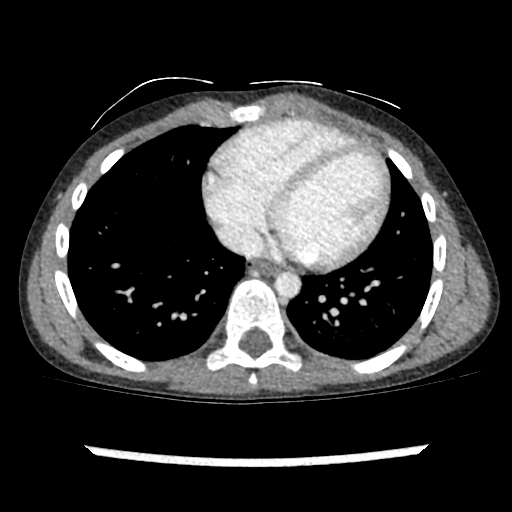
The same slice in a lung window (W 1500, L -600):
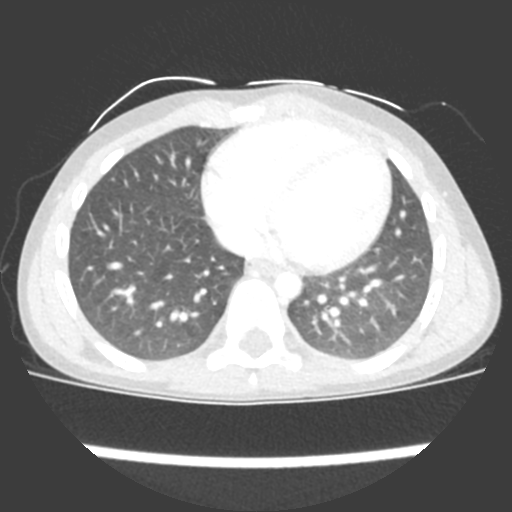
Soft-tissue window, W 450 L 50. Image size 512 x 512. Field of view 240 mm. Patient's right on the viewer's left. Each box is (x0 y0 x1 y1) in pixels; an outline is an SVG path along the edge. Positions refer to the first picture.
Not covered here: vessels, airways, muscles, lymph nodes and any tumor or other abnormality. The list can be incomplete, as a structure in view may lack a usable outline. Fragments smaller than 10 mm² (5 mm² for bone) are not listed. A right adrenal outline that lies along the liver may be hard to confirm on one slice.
CT, axial slice, 5 y, female, with intravenous contrast.
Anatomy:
Right lung: outline M186 126L227 131L210 150L199 178L201 218L224 250L242 258L243 272L233 282L221 316L200 344L179 355L145 359L111 343L81 309L68 269L70 231L88 193L117 162L147 142Z with a hole M112 261H119L122 267L110 270L107 265Z with a hole M131 283L136 286L132 306L120 296L109 297L115 287H126Z with a hole M201 287L207 291L196 303L193 294Z with a hole M158 299L165 303L161 308L151 310L149 305Z with a hole M176 307L200 314L185 322H171L169 314Z
Heart: outline M288 116L328 124L369 144L383 155L390 179L387 213L370 243L354 259L325 273L294 271L267 259L236 253L220 241L204 208L202 176L218 147L252 124Z
Vertebral canal: outline M251 328L263 329L268 335L269 346L267 350L261 355H249L245 353L240 347L241 335L245 330Z
Esophagus: outline M249 260H258L272 264L279 270V273L275 277L251 275L246 272V263Z
Left lung: outline M306 280L310 282L317 280V283L326 290L331 287V281H335L333 287L340 292L336 298L337 302L335 304H329L326 293L324 291L318 293L314 297L315 301L321 306V310L318 314L315 313L311 317L310 323L320 336L322 332L318 323L322 320L332 332L327 339L335 342L336 337L338 336L346 344L344 348L337 350L335 347H332L329 350H326L315 347L302 336L298 328L292 322L288 314V307L290 303L302 293L307 283Z; outline M391 166L409 185L423 211L431 243L427 292L419 312L398 337L370 355L358 356L352 352V342L341 329L342 308L351 303L368 308V295L375 291L385 308L394 317L396 315V305L378 290L384 286L379 277L369 278L359 290H346L351 266L378 239L390 212Z with a hole M373 263L378 267L367 276L354 272L360 265L365 267Z
Bone: (55 224 68 257); outline M56 271L64 273L69 281L76 302L75 316H72L67 310L57 290L55 285Z; (71 183 86 209); outline M97 343L108 345L139 361L143 364L144 370L130 371L116 365L97 348Z; (100 149 123 173); outline M254 279L263 282L273 292L283 323L281 338L283 347L289 354L296 356L301 364L295 371L278 363H271L264 367L229 363L213 370L207 365L210 355L221 350L226 344L228 312L237 287L245 281Z with a hole M254 325L265 330L273 343L270 350L255 360L237 346L243 332Z; (230 105 262 121); outline M401 345L405 346V349L402 353L388 366L379 371L371 373H360L354 368L355 364L374 358Z; (389 150 412 178); outline M439 279L442 282V292L440 295V299L431 319L423 328L421 326L422 322L420 319L421 312L432 284Z; (421 192 435 221); (434 235 446 271)
Body surface (skin): outline M289 81L320 84L369 102L407 125L435 153L471 212L495 270L498 310L484 340L456 364L417 381L355 395L274 402L220 403L138 395L73 377L47 362L32 344L22 321L18 293L20 264L36 214L75 151L111 120L167 96L195 90L253 89Z